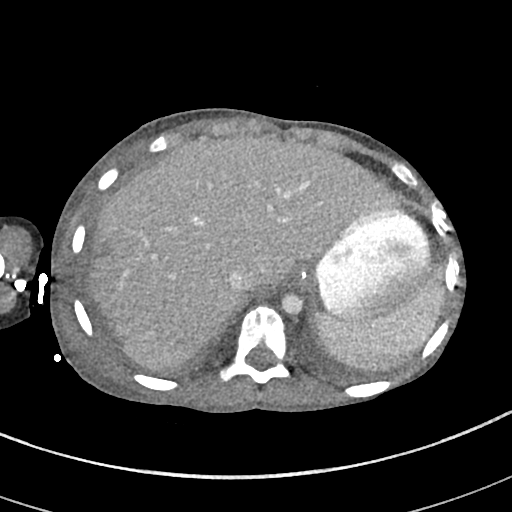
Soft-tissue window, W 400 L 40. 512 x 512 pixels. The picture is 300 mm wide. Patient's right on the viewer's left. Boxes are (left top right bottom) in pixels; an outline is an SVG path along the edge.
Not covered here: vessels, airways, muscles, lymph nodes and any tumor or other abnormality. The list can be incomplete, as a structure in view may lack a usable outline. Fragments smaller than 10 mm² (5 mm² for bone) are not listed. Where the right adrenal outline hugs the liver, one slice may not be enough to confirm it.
Axial CT image, 10 y, female, contrast given.
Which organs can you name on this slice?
Spinal canal, esophagus, liver, spleen and stomach.
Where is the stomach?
Outline M380 208L403 212L421 225L431 247V266L413 294L393 309L362 321L336 319L320 299L315 266L352 219L367 210Z.
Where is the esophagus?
At (294 265 312 286).
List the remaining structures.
Spinal canal: (246 345 275 370)
Liver: outline M256 136L298 140L329 149L374 174L396 194L399 201L393 207L379 206L360 211L343 225L320 254L300 261L279 281L244 291L221 329L187 364L172 370H155L136 364L120 347L87 287L94 231L101 208L129 180L182 144L206 138Z
Spleen: outline M437 264L442 268L444 280L439 315L420 352L411 361L393 370L368 372L342 365L325 352L312 326L315 311L350 324L379 318L408 301Z
Bones: (72 226 84 251); outline M76 301H78L82 305L88 317L91 325L90 334L85 331L77 318L75 312Z; (99 170 117 189); (134 375 176 390); (151 137 165 150); outline M259 307L273 310L280 318L283 325L284 352L279 358L267 345L265 337L262 336L244 356L243 360L247 365L261 372L281 364L288 374L286 376L271 377L263 383L255 381L246 373H236L224 379L221 374L222 372H225L235 363L244 319L251 311Z; (346 381 389 397); (393 165 417 186); outline M443 324H446L447 328L441 341L430 353L424 356L423 352L427 343Z; outline M434 203L435 207L444 213L445 217L442 219L449 228L445 230L442 235L436 229L432 221V205Z; (445 258 458 289)
Skin surface: outline M203 108L246 110L288 120L330 122L352 128L393 149L425 180L445 208L459 238L466 285L455 329L440 356L423 374L375 399L355 405L303 412L248 410L212 413L133 402L94 387L61 356L50 315L40 302L22 320L1 328V216L22 218L48 235L79 181L118 142L152 120Z